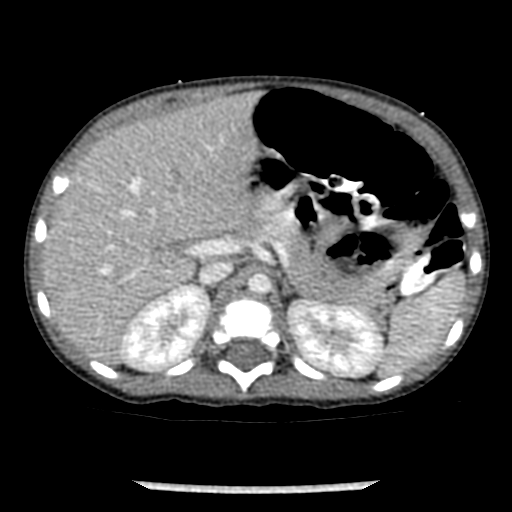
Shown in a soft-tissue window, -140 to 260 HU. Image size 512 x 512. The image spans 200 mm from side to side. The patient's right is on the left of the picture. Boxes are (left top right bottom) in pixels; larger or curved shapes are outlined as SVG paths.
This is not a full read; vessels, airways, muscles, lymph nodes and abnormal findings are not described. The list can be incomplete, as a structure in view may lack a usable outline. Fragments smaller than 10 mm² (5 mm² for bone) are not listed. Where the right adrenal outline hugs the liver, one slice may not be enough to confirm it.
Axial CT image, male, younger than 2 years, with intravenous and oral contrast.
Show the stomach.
Outline M290 185H292L294 189L285 204L276 209L266 212H256L253 210L252 198L255 193L265 192L269 194H277L282 192Z.
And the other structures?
Liver: outline M260 90L264 91L249 110L256 150L248 166L249 204L241 225L226 232L165 244L163 248L166 251L194 262L193 276L148 299L131 315L119 336L117 365H106L83 352L66 336L54 315L43 265L52 220L82 156L103 136L124 126Z
Right kidney: outline M187 284L202 287L210 301L208 320L193 349L177 363L157 371H144L125 364L119 357V346L133 316L156 297Z
Vertebral canal: (228 342 262 368)
Pancreas: outline M251 215H281L288 218L297 230L315 271L325 281L353 290L367 303L369 309L350 303L318 299L299 292L290 278L288 272L289 256L282 244L270 234H251L246 230L245 223Z
Small bowel: outline M261 153L271 154L306 180L322 184L332 191L371 199L383 209L409 202L436 177H441L449 186L465 232L460 237L445 236L414 257L399 277L391 309L382 313L352 286L330 281L319 272L300 230L283 213L294 197L295 184L291 182L274 192L262 189L254 178L253 163Z
Large bowel: outline M284 85L319 89L401 128L433 158V177L406 201L383 207L370 196L334 189L299 173L266 149L252 126V110L258 99L273 88Z; outline M447 239H460L465 242L466 253L463 262L457 267L440 275L420 291L411 295H401L399 292L400 283L408 267L423 254Z
Left adrenal: (282 277 292 295)
Left kidney: outline M299 298L352 306L367 313L377 325L383 340L376 366L358 377H341L307 361L298 351L287 321L289 305Z
Spleen: outline M453 270H460L465 276L464 297L437 348L425 359L407 369L378 377V369L388 343L390 317L396 305L404 299L420 295Z
Bone: (35 219 46 241); (37 292 50 316); (53 176 69 193); (91 361 116 378); (167 359 192 375); outline M243 299L261 303L269 309L271 314L269 324L271 328L268 331L275 332L279 338L273 348L264 343L259 337L246 335L233 336L222 343H217L214 340L213 334L216 331H225L220 323V319L221 316L226 313V306L234 301Z; outline M222 360L229 362L240 371L245 373L249 372L260 364L266 362H270L272 364V370L268 374L262 373L257 376L244 390L232 375L227 372H223L219 369L218 365Z; (294 357 323 379); (373 375 401 391); (445 320 462 346); (461 213 475 227); (470 252 481 273)
Body surface (skin): outline M233 75L342 83L379 92L407 104L428 118L459 152L477 190L487 225L490 252L487 287L477 319L462 347L438 375L419 389L378 405L331 410L283 406L208 408L179 403L132 404L115 399L77 377L57 359L42 338L26 296L23 253L32 205L54 160L90 119L128 96L165 84Z